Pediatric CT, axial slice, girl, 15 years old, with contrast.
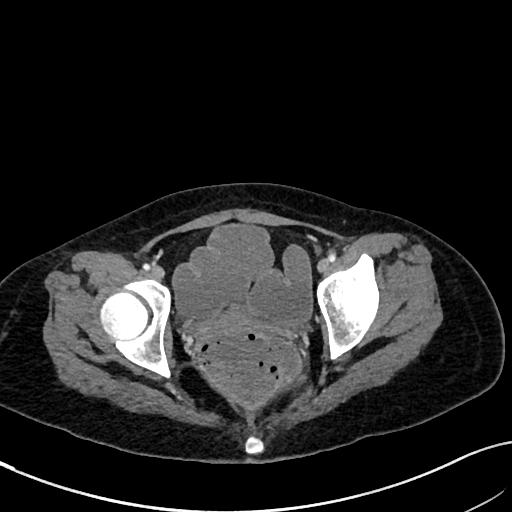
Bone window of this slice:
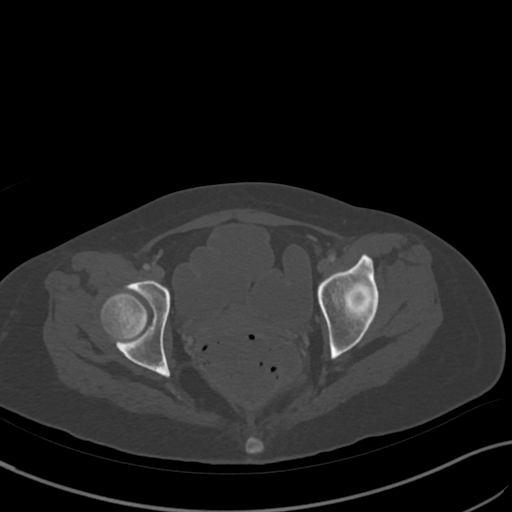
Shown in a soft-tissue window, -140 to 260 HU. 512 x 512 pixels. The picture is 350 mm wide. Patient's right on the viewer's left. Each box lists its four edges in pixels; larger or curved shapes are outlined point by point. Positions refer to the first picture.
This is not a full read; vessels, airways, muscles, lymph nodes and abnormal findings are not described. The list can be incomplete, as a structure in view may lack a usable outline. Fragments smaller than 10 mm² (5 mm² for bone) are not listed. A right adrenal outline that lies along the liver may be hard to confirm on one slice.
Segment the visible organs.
Right femoral head: left=100, top=292, right=147, bottom=339. Large intestine: outline (232, 223) (264, 228) (269, 234) (274, 255) (272, 267) (283, 273) (282, 257) (290, 244) (297, 244) (306, 251) (311, 263) (312, 316) (301, 332) (278, 327) (234, 307) (224, 309) (214, 318) (202, 319) (193, 334) (176, 319) (172, 278) (177, 266) (185, 262) (195, 248) (206, 245) (214, 228). Rectum at outline (239, 329) (253, 329) (284, 338) (297, 348) (302, 359) (300, 375) (256, 410) (226, 398) (202, 375) (194, 361) (193, 349) (200, 334). Uterus and cervix: outline (227, 310) (236, 310) (243, 312) (278, 329) (292, 332) (294, 336) (292, 339) (289, 339) (275, 333) (269, 333) (250, 327) (239, 327) (232, 329) (211, 329) (207, 331) (198, 332) (198, 327) (201, 322) (213, 320). Other bones: outline (142, 280) (156, 281) (164, 286) (170, 295) (170, 307) (163, 333) (163, 348) (170, 373) (168, 377) (133, 362) (116, 347) (118, 340) (134, 338) (141, 332) (143, 333) (152, 323) (154, 313) (147, 300) (137, 292) (125, 287) (132, 282); left=246, top=438, right=262, bottom=452; outline (362, 254) (369, 256) (373, 262) (378, 290) (377, 310) (362, 338) (333, 359) (330, 356) (328, 328) (318, 303) (317, 289) (319, 284) (331, 274) (354, 265). Skin surface at outline (240, 182) (292, 186) (352, 206) (392, 214) (422, 227) (454, 248) (480, 275) (501, 318) (505, 355) (495, 382) (477, 397) (418, 425) (366, 437) (313, 455) (263, 464) (199, 463) (136, 455) (76, 437) (0, 406) (1, 278) (28, 260) (158, 198) (191, 188).